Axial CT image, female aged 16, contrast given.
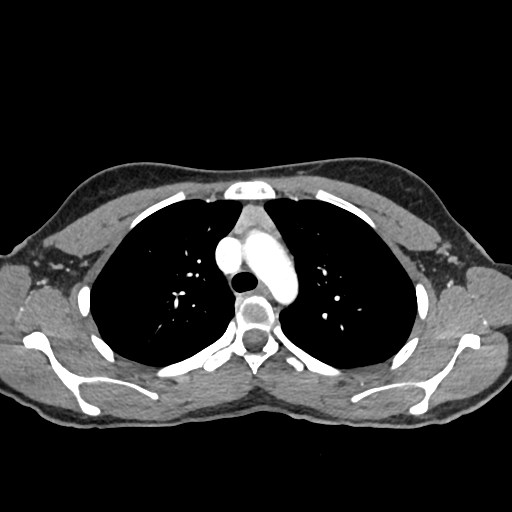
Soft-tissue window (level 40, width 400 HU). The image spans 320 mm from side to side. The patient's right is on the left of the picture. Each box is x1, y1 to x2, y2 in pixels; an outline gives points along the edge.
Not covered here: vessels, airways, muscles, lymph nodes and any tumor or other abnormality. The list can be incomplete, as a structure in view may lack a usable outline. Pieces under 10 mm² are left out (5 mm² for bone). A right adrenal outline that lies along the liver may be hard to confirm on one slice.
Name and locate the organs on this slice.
- Vertebral canal: x1=242 y1=329 x2=267 y2=352
- Right lung: outline [186, 200, 200, 200, 206, 204, 223, 200, 236, 202, 241, 207, 233, 226, 218, 240, 213, 251, 215, 265, 225, 280, 227, 295, 233, 303, 233, 314, 225, 330, 192, 355, 166, 365, 151, 365, 121, 355, 106, 342, 92, 314, 90, 295, 112, 255, 144, 219] with a hole [187, 271, 197, 271, 200, 275, 186, 278] with a hole [180, 289, 186, 294, 179, 297, 175, 310, 171, 293]
- Left lung: outline [281, 199, 326, 202, 351, 213, 362, 220, 395, 257, 413, 286, 416, 307, 409, 334, 393, 354, 375, 363, 339, 367, 313, 356, 291, 341, 283, 331, 280, 313, 298, 297, 300, 281, 295, 256, 265, 207, 268, 202] with a hole [324, 264, 328, 272, 326, 276, 317, 269, 318, 265]
- Thymus: outline [247, 205, 260, 206, 263, 209, 279, 232, 279, 238, 276, 238, 271, 235, 260, 225, 252, 225, 241, 234, 235, 233, 233, 231, 243, 208]
- Esophagus: x1=250 y1=283 x2=273 y2=302
- Bone: outline [33, 332, 41, 332, 47, 338, 54, 357, 69, 372, 85, 378, 104, 377, 134, 384, 149, 392, 155, 393, 157, 397, 154, 399, 134, 387, 124, 383, 116, 383, 113, 381, 104, 381, 99, 379, 88, 382, 83, 381, 78, 384, 79, 396, 86, 403, 95, 406, 99, 410, 99, 413, 94, 415, 84, 412, 75, 394, 62, 381, 53, 369, 49, 357, 40, 349, 27, 348, 24, 345, 23, 339]; x1=78 y1=287 x2=89 y2=315; outline [93, 335, 99, 338, 111, 350, 113, 356, 112, 361, 106, 359, 96, 348, 91, 339]; outline [180, 192, 183, 193, 184, 196, 182, 199, 174, 201, 157, 209, 132, 226, 132, 222, 149, 207]; outline [252, 296, 265, 299, 272, 309, 274, 319, 269, 330, 253, 327, 243, 332, 242, 343, 245, 351, 242, 355, 232, 351, 227, 360, 211, 371, 206, 370, 202, 365, 178, 375, 161, 376, 158, 374, 162, 369, 190, 358, 214, 343, 224, 334, 231, 322, 237, 328, 236, 314, 244, 300]; x1=225 y1=181 x2=274 y2=199; outline [270, 336, 277, 343, 277, 349, 257, 367, 254, 373, 244, 356, 264, 355, 266, 353, 263, 350, 263, 348]; outline [276, 326, 279, 327, 283, 335, 296, 347, 338, 372, 334, 375, 326, 375, 310, 370, 277, 336, 274, 332, 274, 328]; x1=287 y1=358 x2=302 y2=370; outline [320, 190, 348, 202, 361, 210, 372, 221, 373, 225, 371, 225, 355, 213, 339, 205, 318, 198, 316, 196, 318, 191]; outline [392, 384, 403, 385, 397, 385, 385, 389, 380, 389, 360, 398, 357, 401, 352, 400, 354, 396, 366, 390, 388, 386]; outline [414, 338, 417, 338, 417, 343, 413, 351, 403, 363, 393, 368, 392, 365, 395, 356, 409, 341]; outline [467, 333, 471, 333, 478, 336, 480, 346, 477, 349, 474, 349, 469, 346, 463, 348, 456, 356, 451, 369, 442, 378, 435, 389, 430, 394, 427, 401, 427, 409, 422, 413, 412, 413, 410, 411, 410, 408, 419, 403, 426, 395, 426, 391, 422, 387, 416, 385, 416, 383, 428, 380, 442, 371, 453, 357, 461, 337]; x1=416 y1=284 x2=428 y2=318
- Body surface (skin): outline [346, 157, 377, 158, 411, 171, 433, 190, 454, 219, 491, 257, 510, 263, 511, 381, 483, 405, 446, 423, 408, 429, 329, 425, 274, 412, 166, 427, 87, 429, 54, 423, 1, 395, 1, 253, 12, 249, 41, 227, 89, 177, 106, 168, 131, 162, 238, 170]